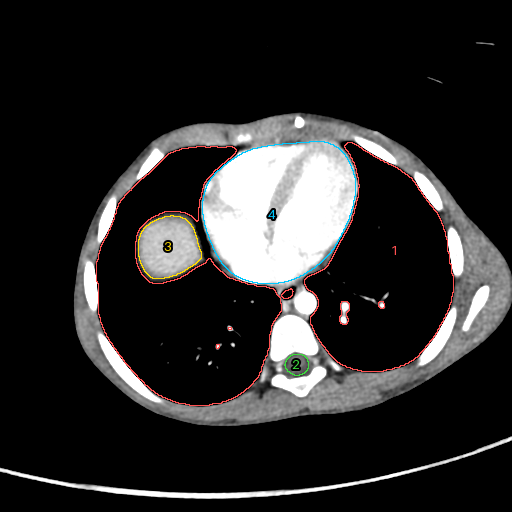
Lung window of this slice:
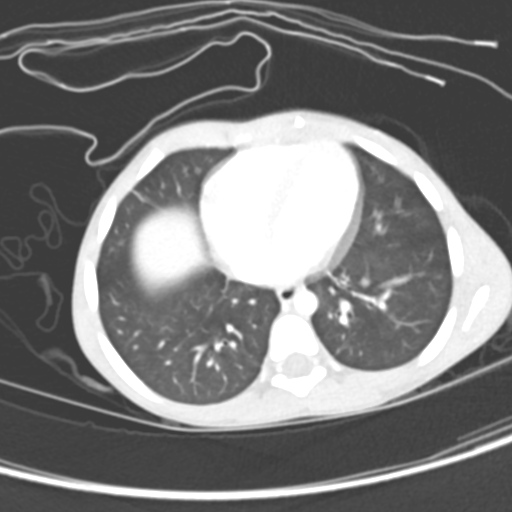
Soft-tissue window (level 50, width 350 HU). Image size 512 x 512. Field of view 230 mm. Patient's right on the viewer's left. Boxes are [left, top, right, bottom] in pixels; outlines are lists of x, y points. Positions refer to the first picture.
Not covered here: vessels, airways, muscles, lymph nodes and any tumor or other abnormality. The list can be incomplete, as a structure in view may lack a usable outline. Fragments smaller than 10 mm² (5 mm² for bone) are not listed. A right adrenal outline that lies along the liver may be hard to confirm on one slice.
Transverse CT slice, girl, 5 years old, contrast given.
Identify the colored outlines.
1: lungs
2: vertebral canal
3: liver
4: heart
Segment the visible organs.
| Organ or tissue | Where |
|---|---|
| Vertebral canal | [284, 354, 308, 375] |
| Lungs | outline 196,146 232,146 236,151 204,183 197,221 184,212 165,211 149,219 139,229 135,257 141,273 150,282 162,283 179,278 210,258 230,278 273,288 280,297 285,290 291,288 293,291 288,298 280,297 281,311 271,326 269,348 258,377 237,396 209,405 172,401 155,393 137,377 104,332 98,314 96,281 100,246 120,200 168,153; outline 347,142 358,145 412,178 441,220 453,275 451,302 433,338 413,360 383,371 361,371 340,364 321,344 310,324 310,316 318,300 306,288 304,279 328,264 352,219 358,196 356,169 344,147 with a hole 342,301 349,304 345,324 339,320; area 96.5 cm² |
| Heart | outline 309,141 324,141 338,147 353,170 355,196 341,236 319,264 294,279 257,283 234,275 216,255 204,225 202,200 208,181 228,161 252,148; area 34.9 cm² |
| Esophagus | [279, 284, 297, 301] |
| Liver | outline 170,215 185,218 191,224 201,251 201,258 176,275 152,278 144,271 140,263 138,239 146,225 158,218; area 6.4 cm² |
| Bone | outline 88,261 91,262 93,265 97,290 97,304 94,310 91,309 88,304 84,290 84,270 86,262; [97, 197, 115, 241]; outline 99,334 101,334 107,340 131,372 154,396 160,400 159,401 153,401 145,397 136,391 118,374 103,352 98,338; [137, 149, 163, 178]; outline 286,315 300,317 307,324 317,344 317,351 314,354 307,355 298,351 293,351 278,361 272,359 270,353 274,326 278,320; outline 318,366 322,367 325,370 325,375 304,396 297,396 287,389 272,384 272,378 278,374 281,374 288,379 308,376 312,370; outline 355,137 363,138 382,147 393,156 396,162 392,163 372,153 359,144; [414, 172, 442, 209]; outline 453,308 456,312 455,320 446,342 432,359 423,364 420,364 420,357 433,340 447,315; outline 450,228 452,228 457,233 462,246 463,267 462,271 458,275 455,274 453,271 450,258 450,251 448,246 448,231; [463, 286, 489, 330] |
| Body surface (skin) | outline 291,112 324,114 353,122 392,139 416,156 510,260 510,317 479,345 432,378 364,411 308,415 261,426 234,428 207,426 157,412 117,387 89,358 78,337 74,318 75,283 91,223 128,167 146,147 164,134 192,124 243,122 |